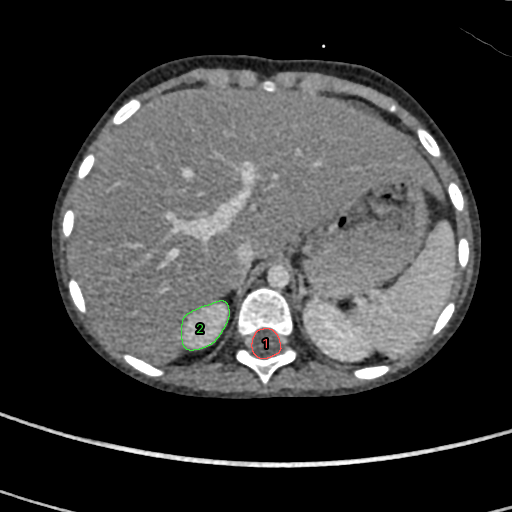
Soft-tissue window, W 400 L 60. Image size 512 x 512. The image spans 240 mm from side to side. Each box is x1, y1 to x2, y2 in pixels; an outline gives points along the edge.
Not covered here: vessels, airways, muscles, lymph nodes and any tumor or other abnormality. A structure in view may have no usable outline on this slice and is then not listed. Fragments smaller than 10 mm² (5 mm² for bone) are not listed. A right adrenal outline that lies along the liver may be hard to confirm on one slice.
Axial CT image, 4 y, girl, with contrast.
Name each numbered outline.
1: spinal canal
2: right kidney
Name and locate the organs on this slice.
Spinal canal: x1=251 y1=328 x2=281 y2=358
Liver: outline [190, 89, 290, 92, 332, 102, 375, 118, 401, 135, 423, 158, 439, 183, 443, 199, 413, 176, 396, 173, 369, 184, 276, 251, 254, 255, 249, 244, 239, 244, 235, 248, 238, 263, 235, 286, 221, 297, 187, 311, 180, 321, 180, 352, 164, 363, 155, 364, 121, 348, 95, 318, 76, 268, 74, 223, 80, 198, 96, 162, 131, 116, 157, 98]; 119.8 cm²
Spleen: outline [440, 220, 449, 223, 454, 239, 455, 261, 449, 295, 425, 337, 409, 351, 392, 359, 370, 342, 347, 313, 393, 287, 419, 255, 428, 235]; 15.6 cm²
Stomach: outline [395, 175, 415, 180, 425, 200, 428, 226, 419, 251, 400, 272, 375, 289, 346, 298, 320, 295, 304, 270, 306, 235, 368, 187]; 23.5 cm²
Right adrenal gland: outline [248, 263, 251, 264, 244, 276, 239, 292, 237, 294, 237, 285, 242, 269]
Left adrenal gland: x1=296 y1=273 x2=308 y2=303
Right kidney: x1=181 y1=300 x2=229 y2=350; 3.9 cm²
Left kidney: outline [315, 298, 343, 313, 369, 340, 372, 345, 372, 351, 366, 357, 355, 361, 339, 360, 329, 356, 315, 344, 308, 334, 302, 315, 302, 310, 306, 303]; 6.0 cm²
Bones: x1=63 y1=211 x2=73 y2=235; x1=69 y1=280 x2=84 y2=311; x1=78 y1=155 x2=94 y2=178; x1=113 y1=100 x2=139 y2=123; x1=124 y1=355 x2=161 y2=375; outline [242, 350, 247, 352, 250, 356, 260, 360, 267, 360, 284, 354, 288, 350, 292, 351, 295, 354, 295, 356, 288, 363, 278, 366, 271, 373, 267, 381, 264, 382, 260, 375, 253, 368, 241, 362, 237, 358, 238, 353]; x1=239 y1=288 x2=291 y2=334; x1=264 y1=82 x2=273 y2=91; x1=355 y1=366 x2=388 y2=379; x1=418 y1=130 x2=439 y2=156; x1=433 y1=304 x2=453 y2=333; x1=448 y1=183 x2=463 y2=210; x1=458 y1=239 x2=468 y2=266
Skin surface: outline [210, 54, 332, 60, 367, 67, 405, 90, 449, 142, 465, 172, 477, 208, 481, 236, 479, 270, 473, 296, 457, 329, 432, 358, 414, 371, 379, 387, 338, 397, 193, 397, 156, 389, 125, 374, 101, 357, 73, 324, 56, 280, 51, 230, 56, 199, 76, 154, 112, 102, 138, 77, 173, 60]